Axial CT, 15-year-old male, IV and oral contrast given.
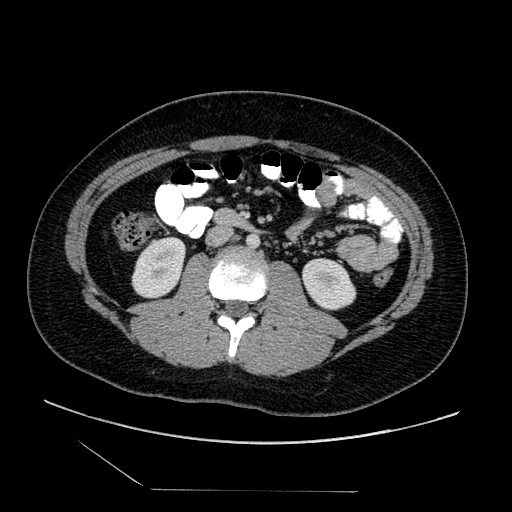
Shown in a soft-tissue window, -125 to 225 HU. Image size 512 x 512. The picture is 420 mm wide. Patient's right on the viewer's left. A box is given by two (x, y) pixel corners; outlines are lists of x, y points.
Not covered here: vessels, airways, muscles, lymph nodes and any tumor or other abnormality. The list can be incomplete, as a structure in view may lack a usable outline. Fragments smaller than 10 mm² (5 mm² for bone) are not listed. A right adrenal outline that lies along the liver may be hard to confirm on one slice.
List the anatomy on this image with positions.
| Structure | Location |
|---|---|
| Large intestine | (111, 210)-(159, 252); outline (390, 266) (393, 266) (394, 268) (390, 279) (382, 288) (376, 288) (373, 283) (373, 277) (380, 271) |
| Right kidney | (132, 237)-(185, 297) |
| Small intestine | outline (225, 150) (237, 152) (245, 160) (242, 176) (235, 182) (219, 177) (208, 192) (185, 199) (187, 203) (199, 204) (213, 210) (211, 219) (199, 239) (176, 232) (156, 211) (154, 192) (157, 185) (174, 166) (187, 161) (216, 163) (218, 155); outline (265, 150) (291, 152) (327, 170) (365, 181) (403, 228) (402, 240) (397, 245) (397, 259) (363, 271) (336, 255) (333, 249) (343, 238) (357, 234) (370, 234) (377, 238) (380, 233) (377, 225) (343, 220) (337, 206) (322, 211) (303, 231) (298, 243) (288, 238) (284, 228) (302, 214) (306, 204) (292, 185) (284, 186) (269, 180) (259, 170) (259, 159) |
| Duodenum | outline (220, 208) (228, 208) (233, 210) (251, 224) (269, 233) (252, 232) (240, 227) (216, 223) (213, 217) (215, 212) |
| Spinal canal | (225, 298)-(248, 317) |
| Left kidney | (302, 258)-(355, 309) |
| Skeleton | (209, 261)-(265, 300); outline (221, 315) (228, 317) (235, 323) (237, 323) (242, 318) (248, 316) (251, 316) (254, 320) (252, 325) (247, 328) (241, 335) (236, 347) (236, 351) (232, 356) (228, 353) (230, 344) (230, 332) (226, 327) (218, 323) (218, 318) |
| Outer skin contour | outline (224, 90) (283, 92) (350, 108) (400, 136) (419, 153) (437, 177) (453, 207) (465, 244) (467, 300) (453, 347) (443, 362) (416, 385) (382, 403) (348, 415) (304, 419) (279, 417) (224, 403) (182, 403) (126, 393) (71, 367) (40, 336) (28, 304) (28, 256) (44, 204) (59, 179) (79, 158) (141, 114) (173, 100) |